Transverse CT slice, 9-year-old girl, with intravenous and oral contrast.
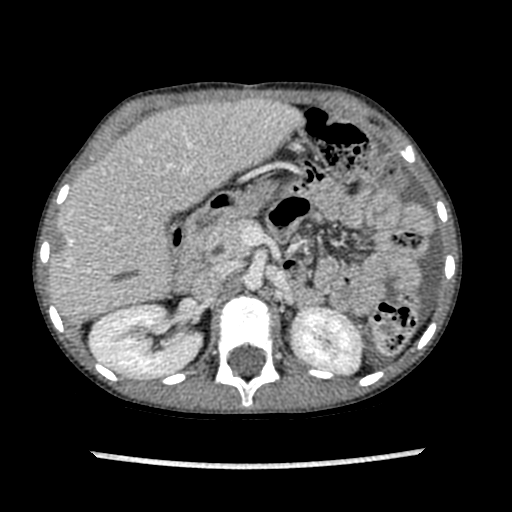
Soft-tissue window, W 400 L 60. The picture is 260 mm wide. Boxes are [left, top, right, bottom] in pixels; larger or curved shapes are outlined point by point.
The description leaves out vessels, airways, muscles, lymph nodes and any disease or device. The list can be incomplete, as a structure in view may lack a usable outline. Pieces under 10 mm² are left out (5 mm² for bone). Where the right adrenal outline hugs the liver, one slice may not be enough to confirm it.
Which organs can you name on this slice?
Spinal canal, liver, stomach, pancreas, duodenum, small intestine, large intestine, right kidney and left kidney.
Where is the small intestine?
Outline 306,158 340,180 383,193 399,194 404,201 421,203 432,211 435,225 427,249 417,258 420,269 419,307 406,301 381,298 365,314 352,316 328,304 297,303 282,267 285,258 300,255 311,261 321,255 351,264 364,260 374,250 373,241 362,231 321,220 304,219 283,245 272,237 265,220 268,205.
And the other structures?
Spinal canal: [228, 345, 263, 375]
Liver: outline 244,98 286,102 300,110 305,121 269,159 235,173 203,201 170,217 165,231 171,262 169,295 110,309 76,327 69,327 49,294 48,261 52,254 64,248 57,220 79,176 99,162 120,137 157,112 188,104
Stomach: outline 268,181 278,181 279,185 272,195 255,206 249,207 237,193 240,189
Pancreas: [207, 218, 256, 262]
Duodenum: outline 223,190 233,191 250,213 244,216 228,217 207,234 203,259 191,279 189,291 187,293 175,293 173,290 174,278 184,241 186,219 203,207 214,194
Large intestine: [167, 220, 182, 251]; outline 310,105 326,108 364,128 373,136 380,152 395,154 406,178 406,189 398,193 383,191 359,175 334,175 313,159 299,135 307,120 303,108; [367, 301, 419, 357]
Right kidney: outline 140,304 164,307 171,322 164,333 149,334 152,351 160,350 160,341 180,330 201,334 201,348 175,373 151,379 131,379 105,367 94,357 88,345 93,325 112,312
Left kidney: outline 306,306 336,310 345,315 355,326 361,337 362,354 359,366 353,373 343,374 316,369 298,358 291,346 290,331 296,316
Skeleton: [40, 242, 49, 262]; [49, 306, 63, 331]; [56, 185, 69, 203]; [96, 364, 116, 380]; [163, 373, 184, 384]; outline 242,296 255,298 267,308 271,359 278,376 277,379 259,386 251,396 251,403 247,406 242,403 242,396 235,386 216,380 220,366 220,316 228,302 with a hole 244,342 257,345 267,353 267,361 261,374 248,384 233,376 226,363 228,351; [309, 369, 332, 378]; [360, 372, 382, 385]; [401, 146, 414, 162]; [418, 323, 435, 348]; [437, 201, 447, 221]; [445, 255, 454, 278]
Outer skin contour: outline 291,81 333,84 372,99 402,125 440,178 455,210 461,238 459,290 443,333 426,357 394,385 369,399 334,409 293,414 195,414 147,407 109,394 82,374 65,356 52,337 36,298 32,277 34,242 42,210 54,184 101,119 134,94 191,82